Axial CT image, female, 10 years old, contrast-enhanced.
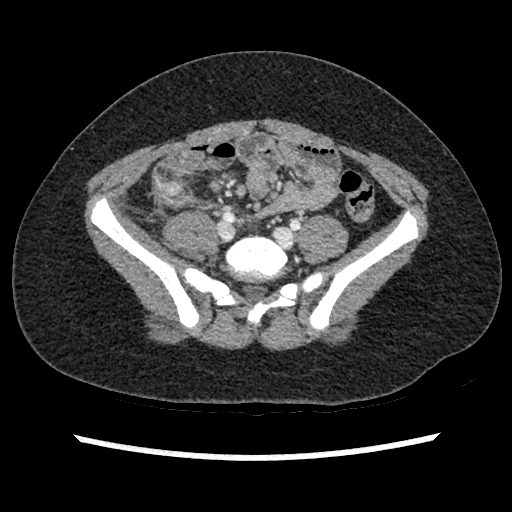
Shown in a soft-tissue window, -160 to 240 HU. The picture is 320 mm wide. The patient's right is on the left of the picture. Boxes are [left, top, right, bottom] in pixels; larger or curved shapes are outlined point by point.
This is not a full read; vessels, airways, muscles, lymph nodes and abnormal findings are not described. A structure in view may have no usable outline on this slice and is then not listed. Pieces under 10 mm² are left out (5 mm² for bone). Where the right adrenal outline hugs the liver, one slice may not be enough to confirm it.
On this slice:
Small bowel at outline 254,132 290,137 311,146 332,146 342,161 335,180 337,196 315,209 301,208 254,217 253,214 269,204 288,180 298,179 290,168 280,167 277,170 278,179 265,197 259,199 247,193 244,186 247,168 238,159 236,140. Large bowel at [162, 141, 236, 175]; [336, 168, 376, 223]. Bone: outline 103,198 116,220 131,238 173,268 180,285 198,314 198,320 194,325 189,327 180,321 174,300 159,276 92,222 92,210 96,202; outline 188,268 195,269 210,279 221,282 226,285 234,303 219,305 217,303 217,300 210,291 200,291 197,289 194,285 186,280 184,274; [226, 237, 286, 275]; outline 286,284 295,284 297,287 296,295 292,299 294,302 292,305 270,306 261,315 257,322 248,319 249,312 253,309 256,304 261,303 268,305 276,301 281,295 280,290; [303, 273, 322, 291]; outline 407,212 415,218 417,236 385,255 353,278 334,302 327,325 320,329 314,327 310,322 310,316 330,288 335,275 379,245 397,227. The body surface (skin) is at outline 245,50 278,50 320,58 360,74 386,90 448,148 467,175 487,214 501,264 499,300 489,325 470,346 444,359 396,393 369,401 330,406 178,404 131,397 87,385 60,373 37,354 18,323 12,294 16,237 30,201 67,146 100,113 149,78 190,60.